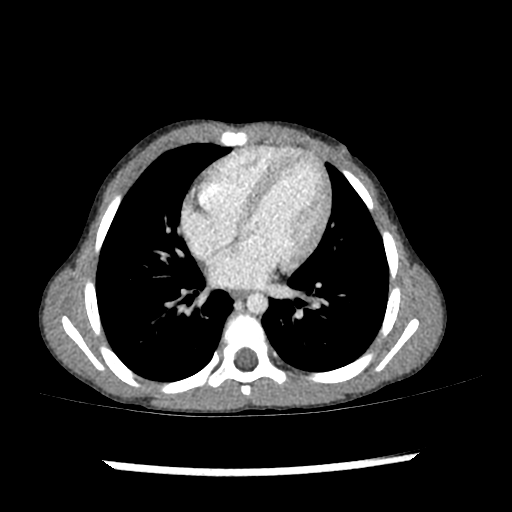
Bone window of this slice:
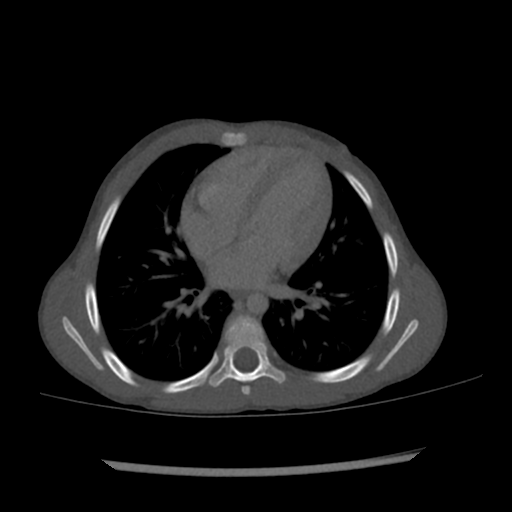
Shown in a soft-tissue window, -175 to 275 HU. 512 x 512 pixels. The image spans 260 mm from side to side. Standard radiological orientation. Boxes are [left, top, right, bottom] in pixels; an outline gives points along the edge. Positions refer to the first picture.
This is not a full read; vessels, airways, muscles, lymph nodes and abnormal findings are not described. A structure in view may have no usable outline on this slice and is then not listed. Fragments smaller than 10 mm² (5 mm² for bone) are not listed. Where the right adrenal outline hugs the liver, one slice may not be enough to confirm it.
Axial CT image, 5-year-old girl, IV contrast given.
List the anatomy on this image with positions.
Right lung: outline 194,143 216,144 228,149 193,180 179,213 177,233 205,284 190,304 183,301 192,292 185,288 180,290 176,299 165,304 169,308 175,307 179,314 189,316 211,292 223,290 233,301 232,309 223,324 217,346 203,367 182,379 157,381 135,373 112,349 98,310 96,271 110,225 129,189 160,155
Nipple region of the right breast: [130, 148, 139, 157]
Heart: outline 248,146 296,147 318,158 330,184 329,214 311,252 276,283 266,287 215,286 205,277 188,245 181,228 180,214 198,176 226,154
Esophagus: [230, 289, 248, 300]
Spinal canal: [236, 348, 256, 369]
Left lung: outline 329,165 340,172 356,192 381,237 388,270 387,300 381,325 359,356 334,369 308,371 291,365 278,354 268,339 262,317 271,299 302,300 304,304 297,307 292,315 297,320 303,317 306,308 316,310 328,303 314,292 307,294 291,287 288,280 317,247 326,229 332,211
Nipple region of the left breast: [337, 144, 351, 158]
Skeleton: outline 63,316 65,316 78,331 89,350 103,366 104,368 102,370 99,370 91,362 81,348 66,333 62,324; [85, 282, 99, 334]; outline 117,196 119,197 119,203 103,240 99,248 96,250 95,244 99,224 108,206; outline 102,347 111,351 131,372 133,380 138,384 137,386 130,385 122,381 109,368 101,353; outline 240,314 254,318 259,324 267,347 266,353 269,362 282,371 286,378 281,383 265,376 247,382 227,378 215,387 206,380 202,385 182,392 164,392 162,390 164,386 188,378 202,370 215,353 217,353 218,360 209,375 212,375 221,366 224,359 223,351 228,344 225,339 226,330 229,323 with a hole 244,346 251,348 258,357 258,365 250,372 241,372 233,364 235,352; [221, 132, 246, 145]; outline 368,354 371,354 371,359 367,365 359,373 349,379 335,383 317,382 311,379 315,374 329,372 341,368; outline 345,170 357,178 367,190 373,205 371,208 366,204 350,183 344,173; outline 413,319 416,319 418,321 418,326 416,330 404,342 383,368 377,371 377,366 396,344 409,322; outline 395,288 398,288 400,293 400,303 398,312 392,328 384,335 382,328 387,304 390,294 392,290; [383, 232, 398, 277]
Outer skin contour: outline 187,120 280,121 302,125 338,141 367,167 385,192 407,239 433,276 443,297 443,335 432,356 420,369 369,395 336,405 228,415 181,415 110,399 79,380 57,361 42,337 39,323 40,304 47,284 78,242 98,191 115,165 148,135